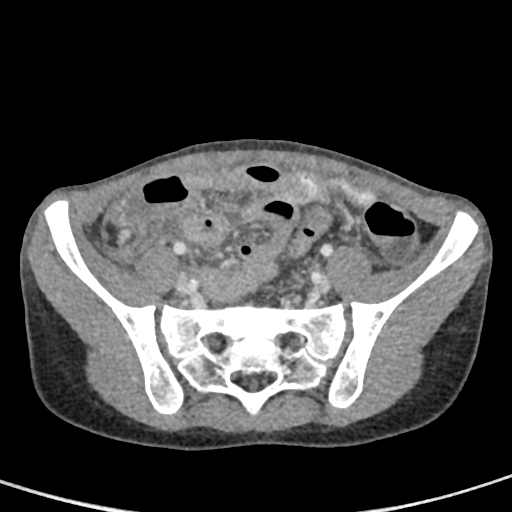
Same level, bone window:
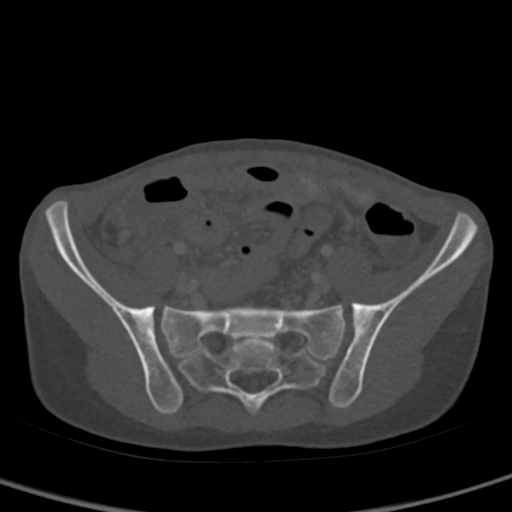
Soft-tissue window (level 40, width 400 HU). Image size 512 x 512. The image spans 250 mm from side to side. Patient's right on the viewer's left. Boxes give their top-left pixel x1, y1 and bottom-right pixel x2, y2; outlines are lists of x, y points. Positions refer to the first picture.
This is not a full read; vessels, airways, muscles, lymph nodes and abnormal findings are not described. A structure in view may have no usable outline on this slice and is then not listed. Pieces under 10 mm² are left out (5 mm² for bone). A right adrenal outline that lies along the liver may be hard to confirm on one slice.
Transverse CT slice, boy aged 9, contrast given.
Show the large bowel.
Outline [171, 173, 177, 174, 187, 185, 191, 195, 189, 207, 162, 227, 155, 242, 137, 261, 122, 265, 110, 260, 102, 249, 100, 234, 104, 215, 112, 200, 138, 178]; x1=264 y1=285 x2=275 y2=294; outline [312, 204, 320, 205, 331, 213, 331, 226, 324, 234, 311, 244, 308, 251, 299, 260, 291, 265, 285, 265, 280, 259, 281, 255, 288, 241, 298, 229, 306, 210]; outline [376, 199, 401, 208, 413, 218, 419, 241, 417, 254, 410, 263, 402, 266, 389, 265, 380, 256, 371, 241, 364, 226, 363, 213, 366, 207]; area 23.2 cm².
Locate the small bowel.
Outline [245, 162, 271, 162, 326, 171, 343, 176, 376, 194, 360, 207, 347, 199, 334, 206, 310, 202, 278, 255, 279, 274, 247, 297, 229, 303, 215, 303, 203, 297, 201, 282, 188, 270, 208, 266, 224, 271, 240, 262, 236, 251, 239, 244, 259, 244, 270, 238, 272, 226, 267, 219, 251, 222, 242, 219, 242, 208, 251, 199, 251, 193, 247, 189, 210, 189, 199, 193, 199, 207, 217, 214, 227, 227, 227, 238, 220, 248, 204, 247, 185, 238, 164, 238, 162, 231, 192, 207, 193, 194, 183, 172]; area 29.7 cm².
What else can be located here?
- Bone: outline [59, 200, 67, 202, 68, 221, 75, 244, 86, 267, 99, 284, 124, 305, 155, 307, 155, 340, 182, 392, 181, 404, 174, 412, 161, 413, 154, 407, 145, 389, 141, 362, 122, 323, 111, 307, 73, 272, 57, 250, 45, 211]; outline [338, 304, 343, 308, 345, 321, 343, 337, 335, 355, 323, 362, 325, 372, 318, 383, 303, 388, 281, 389, 270, 395, 255, 413, 250, 412, 235, 395, 200, 390, 192, 385, 178, 368, 183, 358, 170, 353, 161, 328, 165, 305, 184, 310, 246, 306, 302, 310] with a hole [289, 330, 308, 338, 306, 347, 297, 353, 281, 351, 271, 340, 277, 333] with a hole [211, 331, 229, 335, 234, 340, 233, 345, 226, 352, 210, 353, 199, 338] with a hole [240, 368, 249, 371, 270, 369, 278, 374, 278, 378, 260, 392, 248, 393, 229, 380, 230, 373]; outline [458, 212, 467, 214, 476, 224, 477, 231, 472, 240, 458, 258, 423, 282, 392, 310, 373, 343, 361, 391, 348, 406, 336, 407, 330, 402, 329, 393, 336, 372, 354, 337, 351, 303, 381, 303, 396, 296, 414, 282, 440, 250]
- Body surface (skin): outline [236, 139, 287, 140, 340, 152, 418, 184, 460, 196, 481, 213, 489, 230, 492, 250, 481, 336, 463, 388, 439, 417, 417, 429, 353, 446, 250, 445, 189, 451, 146, 447, 102, 437, 64, 421, 41, 401, 30, 372, 20, 285, 22, 239, 34, 210, 46, 196, 59, 188, 97, 180, 187, 146]